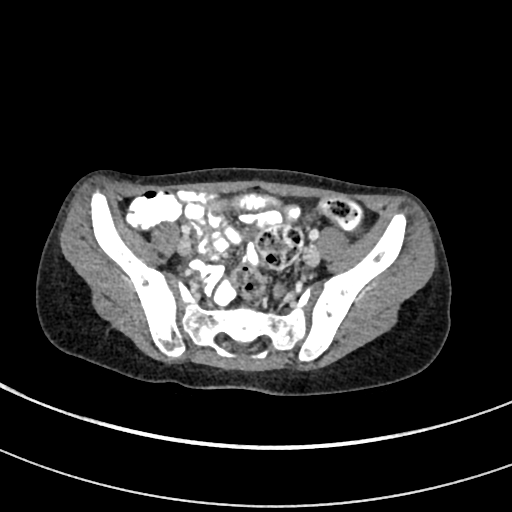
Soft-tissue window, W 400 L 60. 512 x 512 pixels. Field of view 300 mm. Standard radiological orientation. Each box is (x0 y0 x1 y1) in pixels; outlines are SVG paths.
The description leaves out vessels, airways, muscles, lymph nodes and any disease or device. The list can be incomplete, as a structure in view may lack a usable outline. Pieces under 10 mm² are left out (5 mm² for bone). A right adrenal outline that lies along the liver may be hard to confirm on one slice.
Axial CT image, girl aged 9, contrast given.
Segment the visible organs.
- Large intestine: (125 189 182 232); (254 223 304 272); (304 195 365 234); 18.1 cm²
- Small intestine: outline M181 189L224 195L263 191L300 206L299 222L273 223L253 234L252 243L258 263L237 261L229 268L227 278L236 295L224 305L213 306L205 299L190 270L189 262L194 254L193 232L176 191Z; 25.8 cm²
- Rectum: (229 263 267 303); 3.9 cm²
- Bones: outline M95 193L105 197L114 227L124 244L138 259L164 277L175 302V324L184 347L178 356L167 355L158 347L149 330L144 310L130 277L98 243L91 214V201Z; outline M179 282L203 310L243 308L275 316L288 315L295 309L304 292L309 289V297L301 307L305 323L304 334L290 348L278 349L267 334L258 335L250 341H240L220 331L213 336L212 341L232 355L222 356L212 346L194 342L185 330L183 318L186 307L190 303L182 299Z; outline M397 214L403 215L405 228L395 259L356 294L329 345L316 357L301 360L300 350L310 332L313 310L325 283L357 265L374 248Z
- Skin surface: outline M209 168L292 170L356 184L396 188L415 196L427 208L437 226L451 280L449 330L436 357L418 373L382 387L329 395L278 396L244 389L198 390L139 381L68 355L54 346L38 319L36 275L50 229L73 186L84 176L102 170L155 175Z